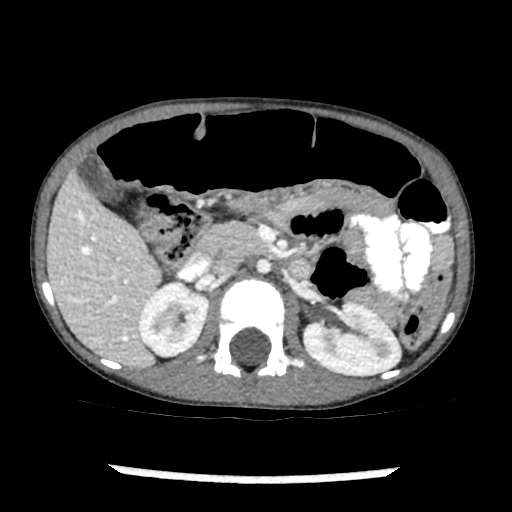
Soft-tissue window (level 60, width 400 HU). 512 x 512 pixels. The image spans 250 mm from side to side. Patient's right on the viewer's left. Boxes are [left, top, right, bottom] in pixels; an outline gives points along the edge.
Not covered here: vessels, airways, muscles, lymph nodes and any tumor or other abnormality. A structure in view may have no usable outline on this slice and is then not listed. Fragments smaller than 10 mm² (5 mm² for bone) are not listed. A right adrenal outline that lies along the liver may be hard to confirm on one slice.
CT, axial slice, 6-year-old boy, with intravenous contrast.
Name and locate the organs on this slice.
The spinal canal is at [231, 329, 267, 363]. Liver: outline 70,170 84,191 136,230 161,270 161,282 146,298 137,317 140,340 154,358 150,365 124,365 96,353 72,333 60,313 48,276 47,238 56,195. The gallbladder is at outline 87,154 91,154 100,160 104,169 121,189 123,194 119,202 110,203 98,199 92,196 78,182 74,169 77,161 82,156. Pancreas: [203, 222, 269, 256]. Duodenum at [174, 247, 213, 282]; [289, 258, 310, 279]. Small intestine at outline 422,177 435,184 449,208 453,260 449,269 437,269 428,274 395,327 365,305 330,299 311,286 308,281 312,271 311,257 323,247 320,241 293,239 263,217 232,212 228,208 237,199 272,202 326,187 346,188 394,202 410,183. Large intestine: outline 274,107 309,110 393,136 416,154 423,165 423,173 406,184 394,199 339,183 318,183 272,194 217,191 187,198 186,202 209,214 211,220 200,240 175,271 168,273 133,218 136,205 149,191 119,184 94,147 120,128 163,116; outline 446,270 451,272 451,280 441,317 429,337 419,347 410,350 400,340 399,329 402,320 425,281 433,273. Right kidney: outline 171,282 180,282 190,290 205,296 208,305 200,332 193,344 179,354 161,356 155,354 144,343 140,335 139,320 148,298 159,288. Left kidney at outline 349,302 361,305 376,314 393,333 401,351 401,358 392,368 371,375 345,375 328,369 306,350 303,332 304,328 313,322 359,337 366,335 346,320 343,306. The bones are at [42, 282, 53, 304]; [101, 359, 120, 369]; [198, 355, 203, 359]; outline 251,279 270,284 280,295 284,310 281,339 283,353 290,361 298,360 303,363 301,366 289,363 281,375 258,374 267,365 271,341 255,326 243,327 231,337 228,344 230,363 239,370 239,376 224,374 214,369 216,363 214,355 218,350 221,335 220,324 230,321 221,317 222,299 235,283; [382, 370, 398, 378]; [442, 313, 453, 332]. Skin surface at outline 196,98 252,98 356,110 387,120 423,138 443,153 453,167 467,201 473,227 475,264 471,296 463,320 449,344 428,366 399,386 350,406 319,411 274,411 192,407 160,401 104,379 68,351 42,312 30,270 32,215 47,172 71,142 109,118 155,102.